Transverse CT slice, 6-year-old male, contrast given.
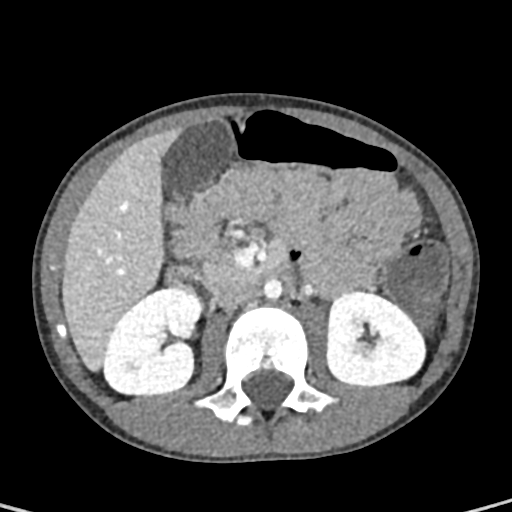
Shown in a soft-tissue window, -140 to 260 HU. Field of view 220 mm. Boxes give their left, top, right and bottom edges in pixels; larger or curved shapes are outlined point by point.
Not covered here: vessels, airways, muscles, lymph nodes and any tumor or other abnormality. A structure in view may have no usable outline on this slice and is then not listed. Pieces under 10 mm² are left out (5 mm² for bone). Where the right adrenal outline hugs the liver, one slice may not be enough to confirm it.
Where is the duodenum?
Outline (175, 264) (190, 266) (217, 289) (218, 298) (216, 305) (212, 311) (204, 313) (202, 311) (202, 304) (199, 298) (190, 291) (165, 283) (164, 276) (167, 268).
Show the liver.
Outline (172, 129) (176, 132) (158, 161) (162, 232) (159, 270) (150, 287) (116, 320) (107, 337) (101, 364) (92, 370) (76, 348) (64, 308) (63, 277) (69, 237) (82, 205) (108, 167) (137, 142).
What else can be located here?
Spinal canal: left=243, top=369, right=291, bottom=406
Gallbladder: outline (214, 117) (226, 121) (233, 134) (233, 147) (226, 164) (200, 190) (180, 199) (171, 197) (163, 186) (161, 176) (162, 161) (167, 147) (187, 125)
Pancreas: left=202, top=262, right=250, bottom=284
Small intestine: outline (248, 165) (274, 169) (306, 168) (318, 172) (328, 181) (333, 174) (350, 171) (392, 176) (397, 180) (399, 191) (409, 187) (417, 196) (421, 223) (385, 254) (372, 285) (331, 300) (321, 297) (310, 284) (304, 284) (298, 295) (279, 279) (258, 274) (257, 270) (274, 238) (262, 221) (249, 223) (241, 217) (224, 218) (219, 225) (217, 241) (208, 253) (190, 259) (174, 256) (168, 245) (182, 227) (164, 219) (164, 205) (192, 204) (209, 193) (231, 171)
Large intestine: outline (263, 107) (284, 110) (389, 148) (398, 157) (400, 167) (395, 173) (359, 169) (330, 172) (300, 165) (243, 161) (236, 155) (236, 137) (230, 118) (241, 119); outline (421, 239) (440, 242) (448, 255) (448, 282) (440, 299) (434, 329) (430, 334) (419, 329) (408, 314) (384, 292) (380, 282) (380, 268) (388, 253)
Right kidney: outline (163, 289) (187, 292) (201, 306) (198, 318) (185, 333) (175, 335) (166, 324) (163, 331) (167, 336) (158, 349) (161, 352) (176, 342) (186, 344) (193, 354) (191, 375) (181, 387) (171, 391) (139, 395) (121, 393) (106, 381) (103, 373) (112, 331) (135, 304)
Left kidney: outline (354, 292) (367, 292) (388, 301) (402, 311) (419, 331) (425, 354) (421, 366) (411, 376) (385, 384) (359, 385) (344, 381) (331, 372) (327, 363) (330, 309) (338, 298)
Bones: left=57, top=325, right=65, bottom=336; outline (262, 307) (280, 309) (298, 321) (307, 348) (303, 368) (305, 382) (334, 400) (319, 411) (313, 407) (298, 411) (284, 406) (283, 402) (294, 387) (294, 379) (275, 367) (262, 365) (240, 382) (250, 403) (241, 408) (231, 421) (223, 420) (211, 408) (196, 402) (217, 394) (224, 387) (230, 332) (243, 314); left=237, top=417, right=250, bottom=424
Skin surface: outline (222, 93) (305, 98) (365, 116) (427, 155) (452, 182) (468, 212) (478, 247) (479, 287) (473, 330) (463, 360) (445, 389) (423, 412) (370, 445) (346, 453) (297, 460) (208, 463) (165, 457) (130, 445) (98, 425) (64, 389) (45, 356) (34, 318) (32, 261) (42, 219) (65, 174) (90, 147) (127, 122) (175, 102)